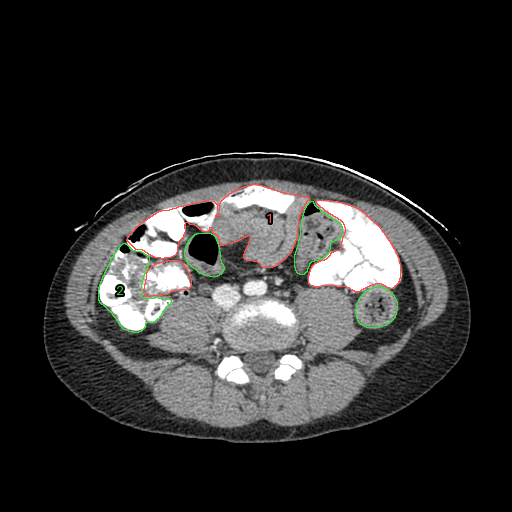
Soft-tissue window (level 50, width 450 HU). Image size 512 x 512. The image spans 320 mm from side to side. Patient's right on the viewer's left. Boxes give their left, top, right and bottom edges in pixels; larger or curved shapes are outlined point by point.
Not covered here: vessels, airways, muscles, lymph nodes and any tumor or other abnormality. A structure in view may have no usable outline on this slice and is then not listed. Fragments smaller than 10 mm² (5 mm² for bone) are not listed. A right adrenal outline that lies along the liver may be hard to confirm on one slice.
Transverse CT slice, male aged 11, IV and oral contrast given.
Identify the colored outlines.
1: small intestine
2: large intestine
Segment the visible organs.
Large intestine: outline (122, 243) (149, 256) (149, 263) (141, 284) (141, 295) (145, 298) (158, 297) (171, 300) (159, 318) (153, 322) (147, 322) (145, 327) (138, 332) (123, 329) (98, 300) (98, 287) (102, 276) (111, 257); left=184, top=233, right=224, bottom=276; outline (310, 201) (313, 201) (321, 211) (341, 224) (342, 235) (338, 239) (330, 242) (329, 252) (323, 258) (312, 261) (307, 271) (304, 274) (299, 274) (294, 267) (294, 254) (300, 235) (302, 215) (306, 205); left=355, top=286, right=397, bottom=328
Small intestine: outline (251, 184) (309, 197) (299, 215) (293, 248) (275, 266) (262, 267) (256, 261) (244, 259) (248, 235) (220, 245) (211, 227) (205, 232) (187, 222) (177, 252) (171, 257) (154, 257) (135, 249) (126, 240) (136, 226) (158, 211) (205, 200) (218, 205) (232, 191); left=143, top=260, right=191, bottom=296; outline (316, 200) (338, 201) (354, 206) (381, 228) (399, 258) (400, 278) (393, 288) (376, 283) (357, 292) (345, 286) (317, 287) (308, 283) (311, 266) (341, 247) (345, 231) (343, 223) (320, 207)
Bones: left=217, top=356, right=248, bottom=383; outline (270, 300) (276, 301) (279, 304) (282, 304) (290, 309) (296, 320) (295, 322) (288, 326) (278, 323) (273, 318) (267, 318) (263, 316) (259, 311); left=274, top=354, right=301, bottom=380
Skin surface: outline (270, 154) (317, 158) (359, 172) (397, 193) (434, 225) (457, 260) (469, 297) (469, 334) (456, 363) (423, 395) (387, 417) (360, 427) (292, 441) (236, 443) (154, 433) (124, 425) (93, 409) (57, 376) (44, 346) (44, 311) (48, 291) (58, 266) (80, 231) (124, 191) (146, 178) (209, 158)